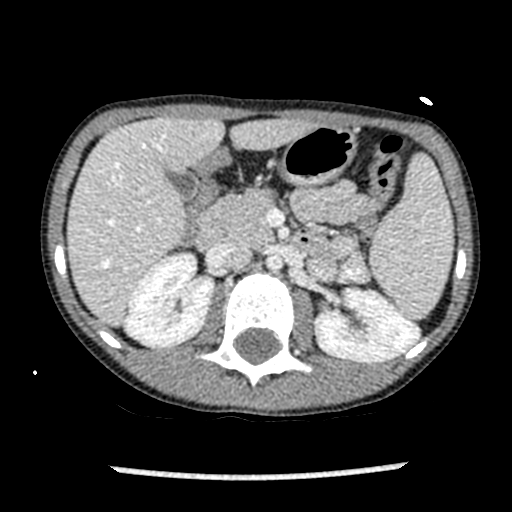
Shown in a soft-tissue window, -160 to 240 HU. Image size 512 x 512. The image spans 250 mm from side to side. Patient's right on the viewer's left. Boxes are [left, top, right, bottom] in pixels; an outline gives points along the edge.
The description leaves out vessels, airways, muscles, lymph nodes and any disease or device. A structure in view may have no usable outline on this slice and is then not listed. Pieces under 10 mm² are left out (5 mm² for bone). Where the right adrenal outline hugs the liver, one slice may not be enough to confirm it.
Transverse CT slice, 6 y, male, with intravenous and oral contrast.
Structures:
The liver is at outline 150,119 219,120 223,131 216,149 188,173 161,169 183,207 183,232 178,243 153,263 133,287 125,303 124,323 112,325 87,306 75,285 68,251 68,213 84,164 101,137 117,126; [230, 119, 316, 149]. The right kidney is at outline 183,252 189,252 196,266 212,278 205,319 200,329 185,341 171,346 149,347 125,328 128,306 139,284 155,266 168,255. Gallbladder: outline 168,173 183,176 193,176 197,181 197,185 193,196 188,200 184,201 168,177. The pancreas is at outline 252,188 268,188 274,194 266,214 266,220 273,236 271,243 264,249 257,250 242,243 219,240 206,249 199,248 196,240 201,213 222,197 236,196. The spinal canal is at [232, 329, 275, 364]. The stomach is at outline 321,126 338,126 353,134 356,148 348,166 337,176 320,185 301,186 283,179 279,173 279,166 285,149. Left kidney at outline 346,284 368,288 382,296 417,327 418,339 397,355 377,362 351,361 324,351 315,336 314,302 318,297 328,301 335,299 338,288. Large intestine: [367, 130, 407, 209]. The spleen is at outline 416,151 425,152 435,164 453,222 453,251 443,289 435,304 420,319 403,312 401,306 385,293 372,270 369,257 382,218 400,200 408,165. The bones are at [54, 246, 65, 273]; [100, 331, 117, 347]; outline 256,273 276,278 287,288 293,310 287,351 293,358 309,366 310,371 290,368 279,373 262,375 252,383 244,372 224,367 203,357 217,351 222,344 225,306 228,304 229,294 241,280 with a hole 250,326 272,329 284,348 261,364 248,363 239,356 232,343 240,331; [408, 341, 426, 356]; [456, 250, 465, 277]. Skin surface: outline 170,94 315,99 362,104 420,116 447,135 463,161 473,189 479,225 479,275 473,299 458,330 444,349 410,382 377,402 331,413 268,417 202,412 165,403 137,390 106,368 78,340 54,302 42,264 40,222 50,172 70,134 93,111 121,100.